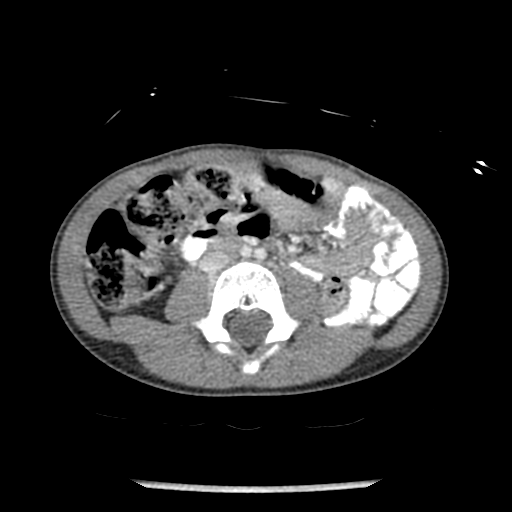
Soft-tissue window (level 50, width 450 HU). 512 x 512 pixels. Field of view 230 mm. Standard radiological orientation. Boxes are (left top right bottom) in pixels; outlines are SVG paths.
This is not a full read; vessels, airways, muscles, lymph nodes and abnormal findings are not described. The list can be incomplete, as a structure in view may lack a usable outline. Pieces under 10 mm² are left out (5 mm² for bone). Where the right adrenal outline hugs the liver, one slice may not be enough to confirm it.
Transverse CT slice, 6 y, girl, IV and oral contrast given.
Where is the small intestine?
Outline M271 166L309 169L354 182L384 205L415 244L421 257V282L403 308L388 319L330 330L325 327L324 319L347 302V292L335 276L309 279L260 248L227 238L212 240L194 261L189 262L182 257V240L196 214L210 206L243 198L252 176Z.
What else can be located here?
- Large intestine: outline M210 164H235L258 171L247 178L245 190L239 198L211 204L196 215L179 241L182 254L165 285L127 308L113 312L102 309L95 302L85 279V238L92 222L127 191L152 176Z; (317 276 347 315)
- Skeleton: outline M242 261L259 264L275 278L285 311L296 322L287 339L272 342L265 340L273 327V319L268 312L258 307L243 310L238 306L222 316L221 325L229 336L226 342L208 341L197 325V322L209 314L215 282L221 273Z; (243 361 259 372)
- Outer skin contour: outline M208 143L320 152L380 178L415 202L439 234L448 264L445 301L438 319L422 343L394 366L360 381L308 393L251 396L190 395L161 389L113 369L88 351L64 322L52 292L50 260L62 222L86 192L113 172L175 149Z